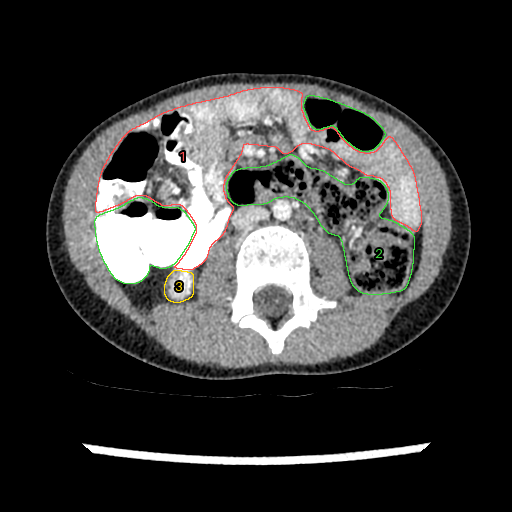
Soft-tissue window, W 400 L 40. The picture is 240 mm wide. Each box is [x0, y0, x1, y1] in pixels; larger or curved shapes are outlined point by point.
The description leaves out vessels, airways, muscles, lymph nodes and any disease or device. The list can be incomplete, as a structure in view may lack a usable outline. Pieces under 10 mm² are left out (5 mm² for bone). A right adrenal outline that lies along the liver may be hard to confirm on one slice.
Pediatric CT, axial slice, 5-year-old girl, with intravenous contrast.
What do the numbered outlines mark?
1: small bowel
2: large bowel
3: right kidney
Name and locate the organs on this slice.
Large bowel: outline 137,197 151,200 159,206 180,208 189,217 195,230 174,264 166,268 151,265 141,281 123,283 113,277 102,259 94,220 99,214; outline 289,154 345,184 351,184 359,177 369,177 385,185 388,200 379,215 403,226 414,236 412,269 404,289 382,294 358,291 350,281 340,238 328,233 301,201 284,196 263,204 237,205 230,200 226,183 234,170 265,166; outline 308,95 327,98 364,112 383,128 385,132 383,139 374,149 361,151 347,142 332,125 321,129 313,128 303,108 304,100
Small bowel: outline 260,87 283,87 301,92 301,109 309,127 315,131 333,127 360,152 373,152 388,136 392,137 415,176 421,210 418,230 414,231 392,217 390,191 381,178 366,175 329,149 310,143 302,143 288,153 282,153 274,146 243,145 223,185 225,197 233,206 225,231 211,245 206,259 193,269 174,267 196,232 194,221 181,205 161,205 145,195 136,195 103,211 95,211 102,168 129,130 180,106
Right kidney: outline 173,270 187,271 193,274 193,294 188,299 180,302 170,301 166,298 164,294 164,284 166,278
Bone: outline 269,226 286,228 301,238 308,254 312,293 320,299 335,302 334,307 319,309 308,327 294,328 284,339 281,351 276,354 262,335 251,328 240,327 231,318 232,302 237,293 236,262 241,245 252,232 with a hole 272,282 285,285 293,294 295,314 277,331 271,330 256,317 252,308 254,290
Body surface (skin): outline 223,73 302,74 357,88 410,117 445,153 460,180 467,202 470,224 468,256 450,302 439,317 411,342 383,359 342,373 199,379 161,369 122,351 95,332 69,304 52,271 46,240 50,197 67,158 94,128 131,104 176,84